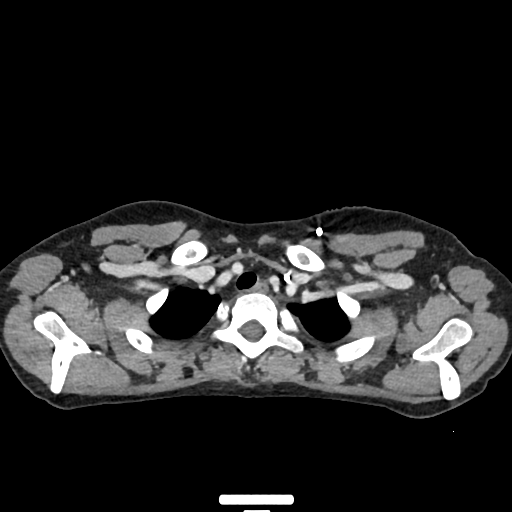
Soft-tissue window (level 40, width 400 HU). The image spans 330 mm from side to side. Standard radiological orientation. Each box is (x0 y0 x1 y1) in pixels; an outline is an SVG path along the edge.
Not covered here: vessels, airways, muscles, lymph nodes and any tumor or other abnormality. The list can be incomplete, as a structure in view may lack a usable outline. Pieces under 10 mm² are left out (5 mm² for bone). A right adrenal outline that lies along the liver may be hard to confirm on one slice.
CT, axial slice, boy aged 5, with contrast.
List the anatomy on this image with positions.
Right lung at outline M178 288L204 290L210 295H217L219 303L209 319L196 332L187 337H165L152 327L150 320L162 307L168 296Z. The spinal canal is at outline M252 320L258 321L263 328L262 335L254 340L245 338L241 330L242 326L246 322Z. Esophagus: (257 282 268 292). The left lung is at outline M320 300L335 301L345 315L349 326L347 330L336 339H320L313 335L304 326L300 317L292 312L289 307L291 305L302 306Z. Bones at outline M47 312L55 313L73 333L85 342L90 350L87 353L76 354L71 359L64 382L58 392H54L50 388L52 376L51 360L55 350L54 343L38 331L34 325L35 318Z; outline M130 328L140 330L151 340L150 353L140 351L129 342L126 335V331Z; outline M163 289H167V295L164 301L154 312H149L146 307V302L150 297Z; outline M189 241H197L201 243L205 247L206 253L200 260L180 267L172 261V255L179 246Z; outline M249 294H262L272 301L277 313L276 324L278 329L284 334L295 338L301 344L299 351L295 352L280 345H270L256 356L249 357L233 343L221 340L215 335L214 333L217 330L225 329L231 323L232 309L238 298Z with a hole M252 318L258 320L266 329V333L257 342L246 340L237 331L244 322Z; (218 304 227 319); (280 310 295 329); outline M297 245H302L311 250L322 261L323 267L317 271H310L294 265L290 261L287 251L290 246Z; outline M339 291H344L346 295L358 303L359 311L355 317L349 316L341 307L337 297V293Z; outline M363 337H373V343L371 347L364 354L349 361L338 360V348Z; outline M453 319L465 322L471 329V335L465 343L454 348L444 357L455 370L460 385L459 394L456 397L447 399L444 397L441 388L439 365L433 360L422 361L415 359L413 353L435 337L443 326Z. The skin surface is at outline M146 200L174 202L235 222L291 220L333 208L365 206L402 212L439 226L510 279V362L472 400L430 417H409L374 405L314 397L185 395L70 409L51 405L30 392L1 356V267L65 228L118 206Z.